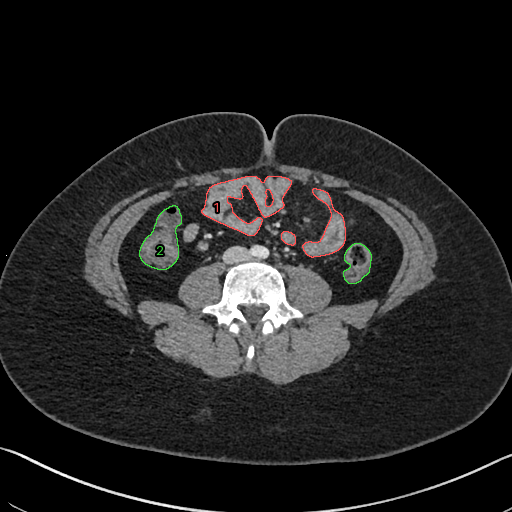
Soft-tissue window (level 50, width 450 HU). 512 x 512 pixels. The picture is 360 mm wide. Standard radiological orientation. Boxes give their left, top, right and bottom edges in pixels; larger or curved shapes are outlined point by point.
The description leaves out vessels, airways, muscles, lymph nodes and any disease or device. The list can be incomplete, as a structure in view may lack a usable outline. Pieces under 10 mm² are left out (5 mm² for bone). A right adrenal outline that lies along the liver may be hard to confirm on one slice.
Axial CT image, 9 y, female, with contrast.
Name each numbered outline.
1: small intestine
2: large intestine
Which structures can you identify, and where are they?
- Small intestine: outline (245, 176) (256, 176) (262, 182) (267, 176) (281, 176) (291, 180) (291, 184) (282, 198) (283, 207) (266, 217) (261, 214) (245, 185) (241, 189) (242, 198) (227, 197) (232, 211) (243, 221) (249, 223) (257, 217) (262, 219) (259, 229) (254, 235) (247, 235) (201, 212) (209, 187) with a hole (267, 189) (273, 199) (269, 206) (265, 204); left=281, top=231, right=295, bottom=245; outline (313, 188) (327, 192) (333, 208) (342, 215) (345, 227) (345, 240) (343, 245) (338, 250) (329, 254) (311, 257) (305, 253) (302, 245) (308, 241) (319, 241) (331, 216) (328, 206) (313, 194)
- Large intestine: left=139, top=205, right=181, bottom=269; left=343, top=243, right=371, bottom=283
- Skeleton: outline (251, 262) (262, 263) (278, 273) (283, 282) (285, 299) (291, 307) (301, 313) (300, 317) (290, 317) (277, 327) (272, 324) (272, 331) (265, 334) (262, 329) (266, 321) (262, 318) (270, 307) (263, 302) (239, 303) (236, 307) (245, 321) (235, 317) (229, 324) (237, 326) (236, 333) (230, 331) (228, 324) (219, 323) (215, 314) (203, 311) (206, 306) (215, 305) (221, 301) (228, 272) (236, 266); left=247, top=346, right=253, bottom=358
- Outer skin contour: outline (208, 112) (247, 114) (266, 128) (298, 114) (317, 114) (351, 122) (405, 150) (471, 209) (495, 242) (511, 278) (510, 380) (472, 423) (447, 437) (383, 459) (254, 465) (171, 455) (91, 437) (55, 423) (18, 390) (0, 363) (0, 274) (24, 231) (51, 200) (118, 146) (161, 124)